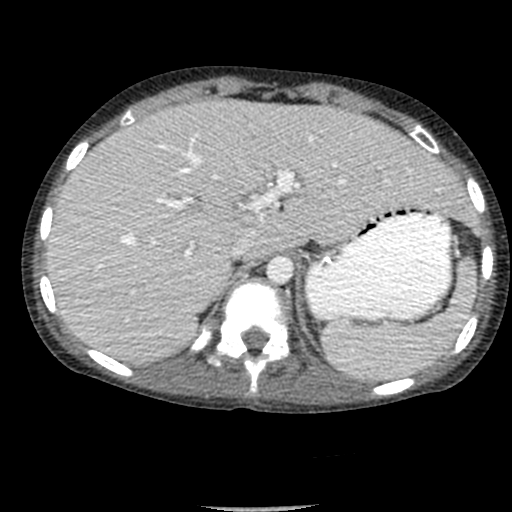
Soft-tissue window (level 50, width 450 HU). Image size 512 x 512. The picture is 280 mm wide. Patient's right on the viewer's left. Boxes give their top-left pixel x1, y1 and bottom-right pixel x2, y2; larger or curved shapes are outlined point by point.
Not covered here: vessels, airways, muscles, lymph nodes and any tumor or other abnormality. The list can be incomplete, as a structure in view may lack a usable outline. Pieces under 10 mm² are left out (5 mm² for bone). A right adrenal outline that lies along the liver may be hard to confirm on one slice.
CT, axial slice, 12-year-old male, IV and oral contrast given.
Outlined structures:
Liver: outline [216, 98, 339, 107, 375, 118, 428, 151, 459, 179, 471, 200, 477, 224, 472, 227, 460, 218, 433, 207, 396, 206, 375, 214, 332, 244, 305, 241, 249, 253, 231, 264, 217, 293, 199, 313, 195, 335, 186, 345, 154, 361, 112, 357, 79, 339, 58, 306, 48, 252, 62, 190, 81, 160, 116, 132, 156, 110]. Spinal canal: x1=242 y1=329 x2=269 y2=350. The stomach is at outline [401, 209, 439, 212, 448, 220, 452, 236, 452, 282, 444, 302, 427, 315, 413, 319, 317, 320, 304, 294, 304, 274, 308, 266, 340, 246, 369, 221]. Spleen: outline [464, 250, 472, 252, 476, 266, 473, 300, 465, 325, 437, 360, 414, 373, 380, 381, 354, 377, 329, 364, 319, 341, 327, 323, 337, 319, 404, 324, 435, 316, 452, 296, 458, 260]. The bones are at x1=40 y1=209 x2=51 y2=238; x1=40 y1=277 x2=55 y2=310; x1=66 y1=143 x2=87 y2=169; outline [91, 350, 96, 350, 112, 358, 125, 366, 130, 373, 128, 375, 122, 375, 101, 365, 90, 355, 89, 353]; x1=123 y1=113 x2=132 y2=123; x1=193 y1=331 x2=209 y2=349; outline [248, 283, 261, 284, 273, 291, 278, 306, 276, 315, 287, 334, 287, 352, 277, 359, 270, 359, 263, 351, 270, 336, 258, 325, 253, 325, 241, 333, 240, 337, 245, 350, 238, 356, 230, 355, 218, 348, 222, 339, 221, 326, 226, 319, 226, 306, 234, 291]; x1=246 y1=360 x2=265 y2=390; outline [405, 378, 408, 378, 412, 381, 412, 383, 405, 389, 388, 394, 379, 394, 375, 391, 375, 389, 379, 386]; outline [416, 127, 421, 128, 430, 136, 437, 147, 437, 151, 432, 152, 428, 150, 412, 136, 412, 132]; outline [471, 318, 474, 318, 476, 321, 473, 334, 463, 348, 460, 350, 456, 350, 456, 342, 467, 322]; x1=468 y1=180 x2=483 y2=210; x1=482 y1=248 x2=492 y2=277. Skin surface: outline [197, 66, 275, 68, 374, 82, 424, 103, 462, 138, 495, 193, 510, 232, 511, 254, 510, 298, 499, 327, 483, 357, 463, 379, 433, 393, 345, 411, 272, 413, 206, 409, 147, 397, 83, 375, 64, 365, 49, 351, 28, 313, 21, 271, 26, 221, 42, 179, 69, 138, 113, 96, 146, 78].